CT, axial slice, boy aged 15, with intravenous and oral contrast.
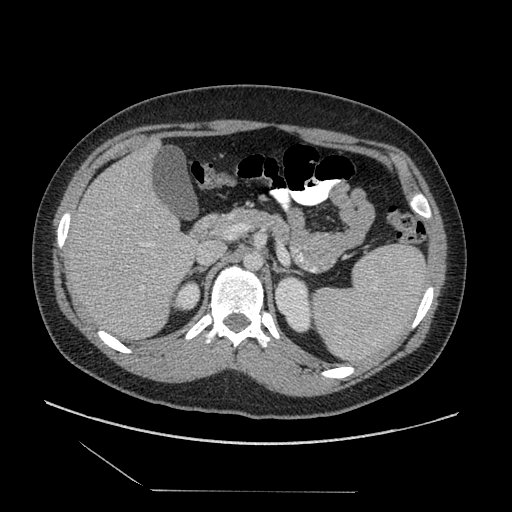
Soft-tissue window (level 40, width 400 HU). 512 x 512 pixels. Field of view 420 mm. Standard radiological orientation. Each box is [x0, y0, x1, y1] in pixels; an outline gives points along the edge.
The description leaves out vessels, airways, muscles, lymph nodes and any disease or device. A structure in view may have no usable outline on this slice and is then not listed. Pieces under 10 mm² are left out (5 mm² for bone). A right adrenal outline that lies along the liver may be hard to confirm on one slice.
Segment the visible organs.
[{"structure": "liver", "location": ["outline 152,140 158,140 160,146 151,163 151,190 179,221 179,230 199,245 173,293 162,326 147,337 133,339 102,329 86,314 68,273 66,243 74,214 95,178"], "area": "area 111.5 cm²"},
{"structure": "gallbladder", "location": ["[152, 145, 198, 220]"], "area": "area 16.0 cm²"},
{"structure": "right kidney", "location": ["[174, 282, 199, 309]"], "area": "area 3.5 cm²"},
{"structure": "large bowel", "location": ["outline 193,157 202,162 212,160 217,169 224,169 233,174 239,180 240,185 225,185 219,189 211,190 202,189 198,186 189,170 189,166", "[385, 204, 428, 242]"], "area": "area 14.6 cm²"},
{"structure": "right adrenal", "location": ["[189, 267, 206, 274]"]},
{"structure": "duodenum", "location": ["outline 218,212 220,213 219,215 211,221 209,232 204,239 196,238 190,233 192,226 200,218 208,214"], "area": "area 2.9 cm²"},
{"structure": "pancreas", "location": ["outline 241,209 255,210 283,218 288,225 287,244 284,244 278,240 268,227 260,226 245,221 234,222 219,233 215,233 213,231 212,224 215,220 231,212"], "area": "area 8.2 cm²"},
{"structure": "vertebral canal", "location": ["[226, 313, 247, 332]"]},
{"structure": "small bowel", "location": ["outline 300,142 309,142 322,154 340,153 347,157 355,167 352,184 364,190 365,197 375,208 364,243 343,252 322,273 311,273 295,262 290,219 268,192 266,183 243,179 235,172 237,162 247,154 264,153 279,158 285,148"], "area": "area 68.8 cm²"},
{"structure": "left adrenal", "location": ["outline 271,261 274,261 274,263 279,268 297,271 303,274 304,276 294,273 275,272 271,266"], "area": "area 1.1 cm²"},
{"structure": "left kidney", "location": ["[275, 277, 310, 331]"], "area": "area 9.8 cm²"},
{"structure": "spleen", "location": ["outline 398,243 416,247 425,261 423,291 411,319 392,341 376,353 354,362 339,358 327,347 314,321 314,292 328,287 351,289 353,269 359,259 376,248"], "area": "area 60.2 cm²"},
{"structure": "bone", "location": ["[57, 214, 69, 246]", "outline 100,331 103,331 115,338 129,351 122,352 110,347 100,337 98,333", "outline 206,315 209,315 211,318 211,322 196,335 187,339 186,335 189,330", "outline 232,267 250,272 261,285 263,296 259,315 261,317 266,313 271,316 279,336 274,337 261,321 259,328 269,338 265,345 255,336 248,336 234,345 227,336 221,336 217,332 207,341 208,334 214,327 211,306 214,285 220,274 with a hole 237,308 251,320 251,323 240,332 234,333 222,323 222,320 232,310 236,312", "[322, 367, 353, 378]", "[411, 195, 431, 220]", "outline 429,288 432,288 433,292 431,303 423,317 416,325 412,326 424,294"]},
{"structure": "body surface (skin)", "location": ["outline 225,84 286,86 354,100 396,118 417,134 431,151 461,218 467,255 465,284 459,312 445,346 433,364 407,387 335,417 246,419 217,413 179,411 140,401 104,385 75,367 54,344 38,307 32,277 34,225 54,173 82,138 121,110 155,96"]}]